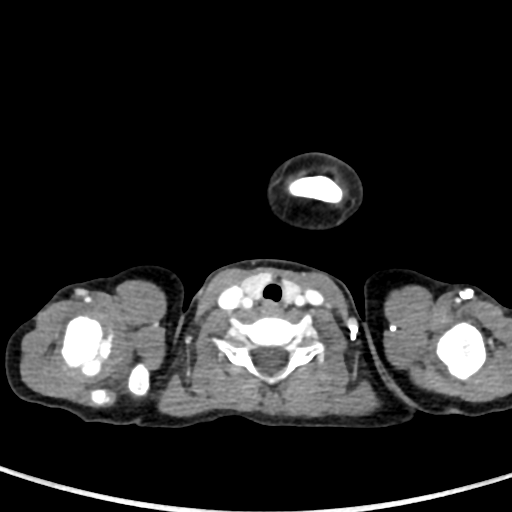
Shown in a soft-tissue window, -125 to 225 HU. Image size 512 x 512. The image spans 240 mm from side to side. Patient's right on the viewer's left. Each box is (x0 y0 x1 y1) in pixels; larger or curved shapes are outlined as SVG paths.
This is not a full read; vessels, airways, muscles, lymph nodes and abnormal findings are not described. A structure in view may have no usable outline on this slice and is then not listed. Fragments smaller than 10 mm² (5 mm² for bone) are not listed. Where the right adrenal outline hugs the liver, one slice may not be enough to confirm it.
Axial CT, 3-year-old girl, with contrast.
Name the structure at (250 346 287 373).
Vertebral canal.
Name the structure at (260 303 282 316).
Esophagus.
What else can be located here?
- Bone: (62 316 111 375); (92 390 107 403); (129 365 148 394); outline M215 340L223 341L235 348L246 347L252 365L258 374L257 375L251 372L245 366L236 365L233 363L220 349Z; outline M306 316L310 318L308 325L314 333L307 335L304 332L295 346L300 348L319 343L322 346V350L316 353L308 362L296 366L283 377L280 376L286 370L295 351L294 349L287 348L297 338L295 335L288 342L282 344H259L254 342L246 334H241L242 338H240L238 335H232L230 333L234 327L231 321L232 319L244 325H250L266 317L279 318L294 325L298 324Z; (292 177 339 202); (437 323 485 379)
- Body surface (skin): outline M256 258L299 262L334 276L346 286L361 315L364 314L366 281L388 268H405L439 280L467 284L510 306V410L477 417L420 415L377 429L282 427L239 418L175 429L104 425L23 399L1 370V353L10 337L67 286L135 266H159L170 270L179 279L184 290L183 305L187 307L203 281L214 271L234 262Z; outline M315 150L333 154L350 164L364 186V201L360 209L342 226L325 232L302 231L282 225L271 216L264 201L265 184L273 169L290 156Z